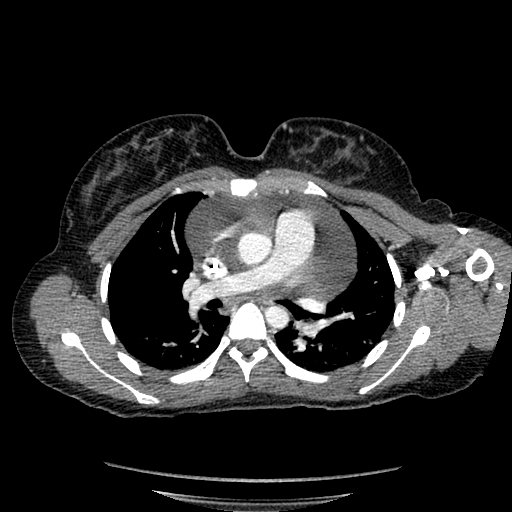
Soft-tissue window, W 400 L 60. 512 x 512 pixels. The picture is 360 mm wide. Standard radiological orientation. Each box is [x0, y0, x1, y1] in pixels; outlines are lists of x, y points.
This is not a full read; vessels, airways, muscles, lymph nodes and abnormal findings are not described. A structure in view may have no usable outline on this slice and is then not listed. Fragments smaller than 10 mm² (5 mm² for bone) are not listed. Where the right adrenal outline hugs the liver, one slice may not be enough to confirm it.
Axial CT, 16-year-old female, IV and oral contrast given.
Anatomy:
Right breast at outline 178,113 202,114 214,120 231,148 229,158 223,163 186,171 159,183 121,208 87,244 75,248 64,246 59,235 63,207 86,161 120,132 152,118; area 54.9 cm². The right lung is at outline 194,192 200,196 186,213 181,229 191,258 191,268 180,290 181,298 187,304 187,316 195,324 188,342 199,348 202,337 210,335 200,319 202,311 210,310 210,301 220,303 215,309 228,321 221,329 216,346 203,357 185,358 180,353 176,363 158,367 129,351 114,330 108,296 110,275 124,249 164,202 with a hole 174,212 180,246 178,255 169,237 with a hole 168,339 178,345 168,348 162,355 161,342; area 55.0 cm². Esophagus at [220, 302, 235, 312]. Vertebral canal at [237, 338, 257, 354]. Left breast: outline 300,117 342,120 380,136 407,166 417,191 417,203 406,208 375,191 349,187 308,171 266,163 264,151 275,128 286,120; area 40.0 cm². Left lung: outline 344,212 369,233 385,255 394,283 393,316 380,340 360,360 329,371 314,371 287,357 279,349 275,335 291,325 297,331 294,344 302,351 308,339 329,324 325,316 327,304 347,286 356,271 355,242 342,217; area 38.9 cm². Bone: outline 66,331 73,332 79,337 80,343 89,358 101,370 131,386 134,389 156,398 158,400 157,403 139,402 129,389 106,376 90,363 80,349 75,346 66,347 61,339 62,333; [100, 264, 110, 301]; outline 102,318 105,318 111,326 115,338 115,342 112,344 103,332 101,326; outline 119,352 126,354 136,361 140,372 139,375 130,371 119,360 117,355; outline 246,303 252,304 257,308 263,317 266,336 287,359 300,368 326,376 327,378 322,382 311,382 289,376 285,371 285,366 270,349 265,338 254,339 245,337 242,339 231,338 229,340 229,343 219,355 212,372 204,380 187,383 172,381 172,377 198,366 215,351 222,338 228,335 232,320 232,309 236,311; outline 233,347 241,352 241,357 246,362 249,362 253,359 252,354 258,348 263,347 267,351 266,356 262,360 257,362 250,370 249,379 247,381 245,380 242,369 239,366 239,364 228,353 230,349; [230, 179, 257, 196]; [303, 181, 325, 196]; outline 422,325 426,325 430,329 430,334 426,341 423,344 413,347 405,355 398,365 379,383 366,392 360,393 359,391 361,388 377,381 392,367 407,349 412,339 412,336 416,330; outline 384,340 387,342 387,345 381,355 368,366 364,366 363,364 368,354 373,348; outline 388,254 391,255 400,272 401,284 399,287 394,280 392,270 388,262; [393, 302, 405, 326]; [465, 248, 494, 281]. Body surface (skin): outline 186,113 200,114 213,120 234,149 250,156 265,146 279,125 292,118 327,117 357,124 384,139 397,151 421,195 459,212 485,218 509,232 510,296 497,339 479,376 465,388 442,397 407,396 356,409 232,409 170,417 121,417 82,403 37,379 27,368 16,344 12,311 25,277 56,242 62,208 72,182 89,157 116,134 152,118.